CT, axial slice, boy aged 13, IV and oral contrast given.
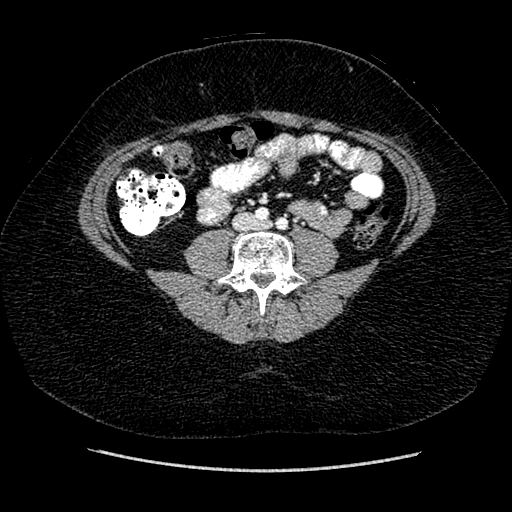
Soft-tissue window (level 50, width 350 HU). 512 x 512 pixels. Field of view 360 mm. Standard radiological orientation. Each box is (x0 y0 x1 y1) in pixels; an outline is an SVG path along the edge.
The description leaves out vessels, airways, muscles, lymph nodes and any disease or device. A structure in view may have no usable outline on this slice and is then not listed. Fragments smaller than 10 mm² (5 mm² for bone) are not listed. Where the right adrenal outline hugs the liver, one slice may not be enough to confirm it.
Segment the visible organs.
- Large intestine: outline M176 140L187 141L194 153L192 173L179 180L185 189L184 203L175 213L162 215L149 233H131L125 229L119 217V210L124 202L116 192V180L123 170L134 166L148 174L156 171L164 173L166 169L162 160L152 154L151 148Z; outline M253 120H270L275 125V132L269 139L255 142L249 154L245 158L236 159L230 155L229 150L219 141L217 135L218 129L225 124H241Z; outline M371 203L389 204L391 207V218L382 229L376 241L370 247L366 249H357L352 245L355 225L363 209Z
- Small intestine: outline M312 132L324 134L331 140H341L350 146L374 150L382 160L378 174L383 181V191L362 208L353 210L339 236L331 237L312 228L286 208L298 200H317L328 210L345 205L344 194L350 190V181L361 170L344 169L326 152L300 157L294 171L286 177L280 176L278 165L273 162L264 176L231 195L232 207L226 218L210 226L197 220L196 195L210 184V175L216 168L251 157L258 145L278 134L300 137Z
- Skeleton: outline M259 232L277 234L290 243L291 266L300 277V283L284 294L277 289H272L265 299L263 313L260 312L258 295L253 289L239 291L225 281H219L232 271L233 247L241 235Z with a hole M260 271L263 273L270 271L275 274V279L265 288L258 287L250 279L252 272Z
- Outer skin contour: outline M258 37L294 38L341 48L384 69L436 118L475 161L505 203L510 217L511 239L509 298L495 344L479 379L467 397L445 413L400 431L363 437L307 433L225 441H161L122 433L70 411L42 393L24 363L1 294L0 240L1 227L26 186L93 101L135 67L171 52L224 40Z